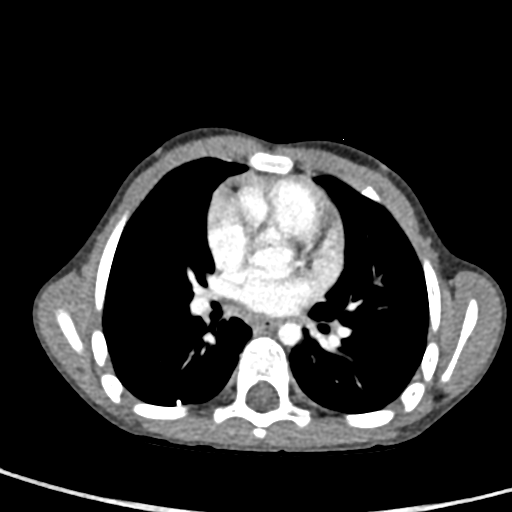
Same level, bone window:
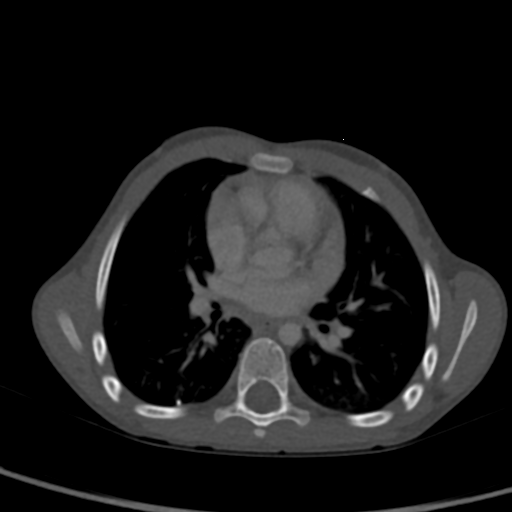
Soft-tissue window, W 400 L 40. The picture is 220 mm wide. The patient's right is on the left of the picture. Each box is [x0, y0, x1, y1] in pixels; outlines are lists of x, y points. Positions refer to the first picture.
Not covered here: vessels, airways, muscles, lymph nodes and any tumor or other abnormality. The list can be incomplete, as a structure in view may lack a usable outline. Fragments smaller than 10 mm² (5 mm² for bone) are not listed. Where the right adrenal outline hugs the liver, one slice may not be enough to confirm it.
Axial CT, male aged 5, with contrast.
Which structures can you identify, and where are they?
- Spinal canal: [249, 383, 276, 410]
- Right lung: outline 203,158 238,164 243,169 225,176 216,185 205,208 205,242 213,263 212,270 204,271 200,279 188,263 184,268 192,292 187,310 189,316 199,318 203,326 202,333 189,343 179,371 192,360 200,342 197,354 201,358 218,344 218,325 222,321 236,318 250,333 227,380 214,395 204,401 186,403 176,397 174,404 160,405 135,395 120,380 114,368 104,333 108,281 118,243 134,213 167,174
- Left lung: outline 322,176 334,177 382,206 406,236 423,272 428,310 423,355 400,393 372,411 351,413 321,405 302,390 290,366 292,350 306,338 316,341 326,352 336,354 342,341 352,333 350,327 336,318 317,320 310,314 316,304 326,300 345,265 342,217 319,182 with a hole 350,300 361,301 352,312 345,309
- Heart: outline 274,176 294,177 318,186 335,207 343,233 341,267 334,282 306,309 285,317 273,317 250,309 228,293 216,269 208,238 209,216 217,204 252,182
- Thymus: outline 249,171 253,171 257,175 257,177 239,187 232,187 226,197 212,204 212,197 214,192 226,179 238,176
- Esophagus: [255, 316, 278, 331]
- Skeleton: [57, 311, 82, 351]; [92, 331, 106, 365]; outline 124,216 125,220 119,234 111,260 103,300 101,307 98,309 96,307 95,302 95,286 98,267 103,251 110,236; [101, 374, 122, 402]; [134, 400, 184, 419]; outline 261,337 273,340 282,349 288,375 287,398 295,408 307,411 309,420 305,425 300,426 291,419 279,419 262,427 265,433 259,437 253,432 257,426 249,420 240,416 230,416 217,422 214,414 217,409 226,408 235,402 242,355 253,340 with a hole 259,379 267,380 277,390 280,405 276,410 258,413 245,404 247,390; [250, 152, 291, 173]; [347, 410, 393, 427]; [362, 186, 378, 199]; [401, 383, 424, 411]; [422, 343, 438, 380]; outline 426,261 429,263 435,274 440,294 440,318 437,328 435,330 432,327 428,289 424,270 424,263; outline 471,300 474,300 476,303 477,318 471,332 462,346 449,378 444,381 442,380 442,375 447,369 456,350 464,319 466,316 466,311
- Outer skin contour: outline 200,128 226,128 276,142 339,143 372,156 398,175 413,192 443,242 458,256 488,274 509,306 510,318 505,333 489,367 476,385 412,439 392,447 341,455 238,455 206,448 179,447 126,431 92,408 46,354 34,326 36,298 47,281 86,240 130,173 171,138